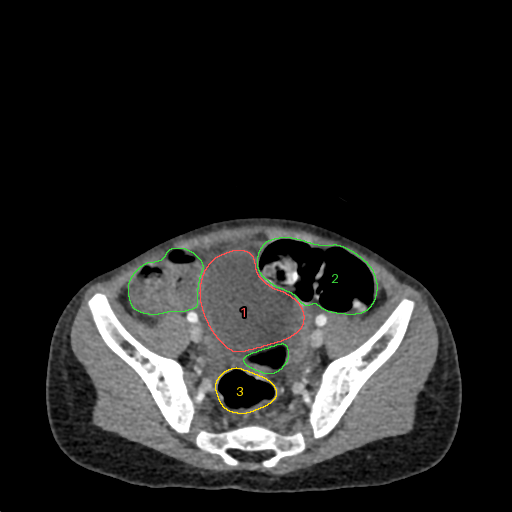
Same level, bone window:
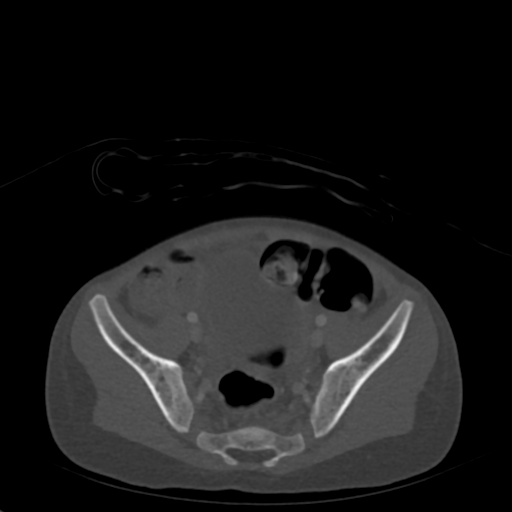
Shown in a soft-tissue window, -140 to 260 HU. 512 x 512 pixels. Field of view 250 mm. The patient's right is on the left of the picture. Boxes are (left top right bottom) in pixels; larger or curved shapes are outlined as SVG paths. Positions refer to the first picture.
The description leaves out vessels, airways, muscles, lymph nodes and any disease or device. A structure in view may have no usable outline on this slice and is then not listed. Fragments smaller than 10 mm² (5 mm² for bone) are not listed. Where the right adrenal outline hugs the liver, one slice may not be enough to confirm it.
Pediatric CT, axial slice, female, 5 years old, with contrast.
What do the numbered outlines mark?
1: bladder
2: large bowel
3: rectum
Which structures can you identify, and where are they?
- Large bowel: outline M171 248H185L193 252L202 262L196 307L185 311H168L158 314L143 313L134 309L128 296V283L131 276L143 264L160 260Z; outline M281 343L287 346L288 358L282 368L278 371L274 373H263L247 366L244 363L243 358L246 355Z; outline M279 237L319 245L336 244L356 253L375 275L377 290L371 306L355 314L331 312L315 303L304 305L290 292L270 283L258 270L257 256L266 241Z
- Bladder: outline M232 250L249 252L258 275L299 303L304 319L296 333L281 341L245 351H232L216 337L202 310L200 283L208 264L215 257Z
- Small bowel: (209 246 226 257)
- Rectum: outline M236 367L269 380L276 389L275 398L267 405L246 413L232 412L224 408L218 399L215 383L224 371Z
- Bone: outline M97 293L105 296L117 320L135 340L151 352L171 359L180 366L187 395L193 407L186 432H179L170 425L139 374L104 341L88 303Z; outline M253 426L287 437H292L299 433L303 438L304 447L296 453L281 457L274 465L267 467L264 465V462L276 455V452L272 448L253 449L250 451L239 447H226L224 452L236 461L232 465L227 463L218 453H212L200 447L197 443L196 439L200 432L221 435Z; outline M404 299L411 301L413 307L399 345L364 382L335 425L325 434L315 437L310 415L327 367L365 343Z
- Body surface (skin): outline M242 217L284 218L330 230L385 258L431 294L451 330L461 378L457 429L448 450L434 465L411 477L378 486L311 493H253L139 486L91 471L63 452L50 428L45 384L52 335L73 296L95 277L153 246L205 224Z